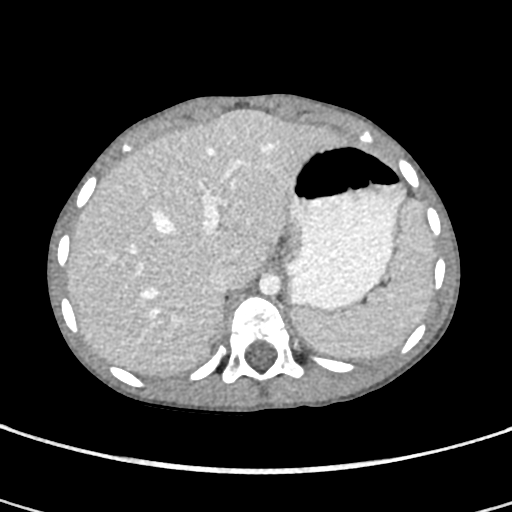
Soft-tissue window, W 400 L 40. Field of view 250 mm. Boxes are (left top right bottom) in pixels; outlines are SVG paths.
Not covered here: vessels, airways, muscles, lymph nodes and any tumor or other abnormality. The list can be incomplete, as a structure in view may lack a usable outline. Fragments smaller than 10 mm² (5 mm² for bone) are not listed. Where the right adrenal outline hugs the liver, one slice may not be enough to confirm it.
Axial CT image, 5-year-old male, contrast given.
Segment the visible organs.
Liver at outline M239 109L259 110L322 126L358 140L322 144L298 163L287 189L283 225L271 253L251 281L232 287L225 294L213 340L195 366L174 376H151L120 367L103 358L88 344L72 308L66 276L76 221L103 175L123 156L155 136Z; 104.1 cm². Right adrenal gland: outline M224 308L226 309L225 326L220 338L212 345L220 327Z. The spinal canal is at outline M260 340L272 344L276 350L277 357L267 369L259 371L254 369L246 361L245 349L251 343Z. Stomach: outline M333 143L373 148L397 171L407 192L399 209V232L381 284L371 290L360 305L328 314L287 303L280 247L289 190L298 168L314 151Z; 39.8 cm². Spleen at outline M409 196L423 205L436 245L433 294L423 318L398 346L378 358L345 360L313 351L297 334L290 310L303 307L326 315L339 314L362 306L370 293L385 286L389 282L388 270L400 233V211Z; 23.9 cm². Bones at (57 235 69 265); (62 299 76 331); (77 177 95 206); (110 367 142 386); (123 145 130 150); outline M220 346H222L225 349V352L221 355L212 371L200 379H192L190 377L191 375L209 361L218 351Z; outline M250 297L262 298L278 311L284 324L283 328L288 335L287 344L291 357L303 371L299 377L281 372L265 379L242 374L229 383L223 380L222 375L232 354L230 337L234 313L241 303Z with a hole M256 337L271 343L278 353L274 364L263 375L253 370L244 359L245 348Z; (314 358 352 372); (360 132 371 141); (399 160 418 187); (402 325 424 352); (427 208 440 235); (435 259 445 288). Skin surface at outline M252 94H293L355 112L384 130L417 163L445 207L457 244L459 291L449 323L439 340L398 377L374 391L331 405L211 411L125 397L103 383L78 360L54 316L46 266L50 238L58 216L92 163L133 124L194 98L245 97Z.